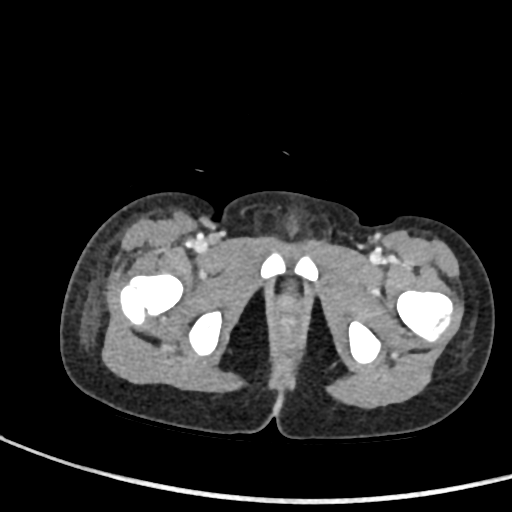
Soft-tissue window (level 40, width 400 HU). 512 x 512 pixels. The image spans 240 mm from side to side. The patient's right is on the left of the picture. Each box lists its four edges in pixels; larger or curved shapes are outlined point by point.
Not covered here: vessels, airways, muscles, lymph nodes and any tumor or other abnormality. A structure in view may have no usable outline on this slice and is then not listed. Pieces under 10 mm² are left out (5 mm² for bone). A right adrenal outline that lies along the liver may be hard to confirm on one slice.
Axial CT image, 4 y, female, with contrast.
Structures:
Right proximal femur at outline (162, 275) (172, 276) (181, 283) (181, 294) (179, 299) (169, 308) (158, 313) (150, 313) (145, 307) (143, 309) (143, 319) (140, 322) (132, 321) (124, 311) (121, 299) (122, 291) (130, 285) (132, 279) (135, 277). The rectum is at outline (284, 314) (293, 315) (299, 323) (299, 332) (296, 343) (291, 349) (287, 351) (284, 351) (281, 348) (277, 335) (278, 323) (280, 318). Urinary bladder: left=281, top=276, right=298, bottom=294. Left proximal femur: outline (406, 292) (438, 293) (446, 296) (450, 300) (451, 308) (449, 323) (434, 340) (425, 339) (416, 333) (401, 317) (397, 308) (397, 301) (399, 297). Other bones: outline (215, 311) (218, 311) (221, 315) (221, 325) (217, 343) (210, 353) (200, 355) (192, 347) (189, 339) (189, 333) (199, 318) (204, 314); left=261, top=253, right=285, bottom=278; left=295, top=256, right=318, bottom=280; outline (353, 321) (357, 321) (365, 326) (380, 343) (377, 355) (370, 362) (360, 363) (354, 358) (351, 353) (349, 341) (349, 326). Skin surface: outline (260, 191) (288, 191) (330, 200) (373, 223) (402, 216) (429, 218) (449, 227) (468, 243) (489, 280) (494, 304) (494, 332) (483, 373) (455, 411) (424, 429) (383, 437) (295, 439) (269, 429) (223, 435) (181, 429) (128, 415) (97, 401) (73, 382) (60, 351) (62, 305) (74, 267) (98, 228) (125, 205) (150, 194) (184, 192) (214, 204) (224, 204).